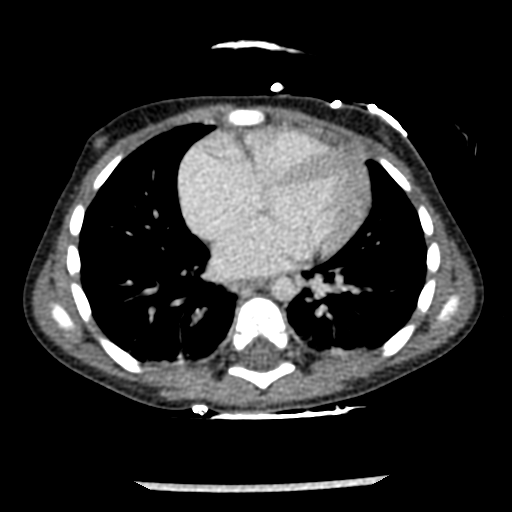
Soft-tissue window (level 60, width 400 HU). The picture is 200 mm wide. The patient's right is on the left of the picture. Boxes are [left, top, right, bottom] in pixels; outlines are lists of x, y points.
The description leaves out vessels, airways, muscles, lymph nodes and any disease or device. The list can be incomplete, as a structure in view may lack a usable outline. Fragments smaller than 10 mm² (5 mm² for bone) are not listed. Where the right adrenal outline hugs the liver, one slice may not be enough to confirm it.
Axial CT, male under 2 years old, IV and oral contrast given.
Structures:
[{"structure": "vertebral canal", "location": ["outline 259,336 267,339 272,343 279,353 279,362 277,365 265,371 254,371 248,369 240,361 240,355 243,348 253,339"]},
{"structure": "right lung", "location": ["outline 193,124 207,126 209,130 188,147 179,161 175,177 177,202 185,226 208,252 203,265 193,267 200,285 232,296 233,315 224,336 206,353 193,354 181,350 173,355 137,357 110,338 94,316 82,284 82,225 91,203 121,162 153,138 with a hole 156,284 161,287 156,294 140,294 146,287 with a hole 203,305 208,308 206,315 191,327 189,314"]},
{"structure": "left lung", "location": ["outline 372,162 396,183 417,214 425,244 423,283 409,317 384,341 348,347 316,343 310,335 299,333 290,323 288,307 294,299 300,298 313,307 312,313 317,319 331,321 334,316 326,301 328,298 345,292 359,296 370,290 348,279 340,267 324,272 319,268 344,247 370,214 373,193 369,164"]},
{"structure": "heart", "location": ["outline 265,124 310,132 355,154 368,174 369,206 349,238 316,263 256,279 218,277 211,270 210,249 190,230 184,219 178,192 180,163 190,147 208,134"]},
{"structure": "esophagus", "location": ["[251, 279, 271, 295]"]},
{"structure": "bone", "location": ["[52, 305, 72, 327]", "[66, 245, 80, 274]", "[69, 205, 83, 235]", "[71, 283, 90, 321]", "outline 117,156 121,157 117,164 105,180 97,188 95,188 94,182 97,176", "[101, 339, 140, 372]", "outline 284,363 290,363 294,367 294,369 289,373 286,373 275,379 264,388 261,388 251,381 242,377 233,375 228,371 230,368 233,367 242,367 247,370 263,373 274,370", "[229, 110, 263, 124]", "outline 253,298 269,300 279,310 285,326 283,331 287,340 282,348 278,347 261,333 253,337 241,349 237,349 234,345 234,335 240,333 236,331 240,308", "outline 382,159 390,163 407,180 410,186 408,190 403,188 392,177 381,163 380,161", "[384, 325, 413, 355]", "[418, 206, 433, 234]", "[418, 280, 435, 311]", "[427, 243, 439, 271]", "[439, 297, 457, 319]"]},
{"structure": "body surface (skin)", "location": ["outline 277,93 319,98 334,108 347,103 362,104 413,145 467,241 481,273 483,303 470,331 440,357 378,389 308,409 284,411 217,413 205,405 163,409 117,393 52,356 26,321 22,297 24,283 54,207 87,140 117,116 144,104 190,96"]}]